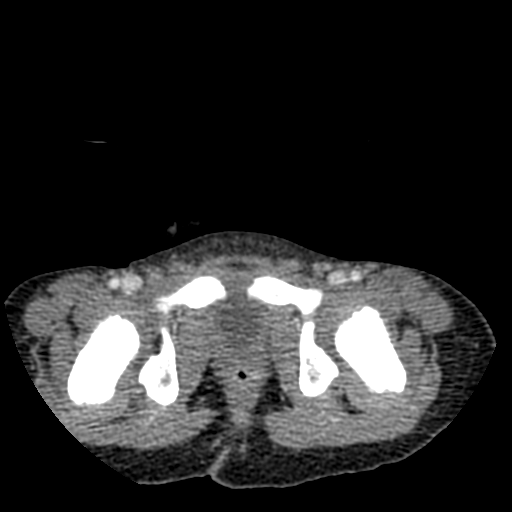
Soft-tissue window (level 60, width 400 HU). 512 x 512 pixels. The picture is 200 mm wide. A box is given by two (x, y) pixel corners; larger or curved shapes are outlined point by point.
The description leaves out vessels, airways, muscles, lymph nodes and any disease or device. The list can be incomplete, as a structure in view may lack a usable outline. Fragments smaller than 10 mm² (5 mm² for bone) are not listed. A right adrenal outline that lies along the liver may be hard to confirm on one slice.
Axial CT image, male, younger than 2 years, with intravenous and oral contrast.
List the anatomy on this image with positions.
[{"structure": "right proximal femur", "location": ["outline (112, 314) (134, 327) (137, 333) (137, 351) (117, 378) (109, 398) (98, 402) (77, 402) (70, 396) (68, 388) (72, 368) (81, 350) (91, 340) (95, 328)"]},
{"structure": "urinary bladder", "location": ["(216, 297)-(262, 345)"]},
{"structure": "rectum", "location": ["(224, 361)-(257, 393)"]},
{"structure": "left proximal femur", "location": ["outline (366, 306) (372, 307) (379, 314) (391, 347) (405, 372) (406, 379) (401, 391) (392, 391) (387, 388) (381, 391) (369, 390) (364, 379) (336, 346) (336, 333) (339, 326) (354, 312) (360, 312)"]},
{"structure": "other bones", "location": ["outline (162, 328) (166, 329) (173, 344) (178, 382) (178, 394) (176, 398) (165, 406) (152, 399) (147, 394) (144, 385) (138, 380) (140, 371) (150, 356) (156, 356) (161, 351) (163, 344)", "outline (201, 276) (211, 276) (217, 279) (223, 286) (225, 295) (199, 308) (192, 308) (182, 303) (174, 304) (166, 312) (164, 312) (158, 307) (158, 304) (161, 302) (159, 299) (160, 298) (173, 294) (195, 278)", "outline (264, 276) (277, 278) (302, 289) (317, 290) (321, 293) (319, 303) (310, 313) (304, 314) (295, 304) (271, 304) (257, 297) (251, 296) (248, 293) (248, 288) (253, 284) (256, 278)", "(299, 321)-(338, 396)"]},
{"structure": "outer skin contour", "location": ["outline (212, 231) (270, 234) (334, 256) (403, 265) (444, 280) (479, 309) (491, 330) (491, 352) (477, 383) (456, 414) (429, 442) (399, 461) (374, 469) (294, 486) (260, 489) (232, 488) (201, 479) (146, 483) (121, 473) (75, 437) (41, 395) (14, 338) (6, 312) (7, 300) (20, 284) (34, 276) (72, 267) (123, 264) (188, 236)"]}]